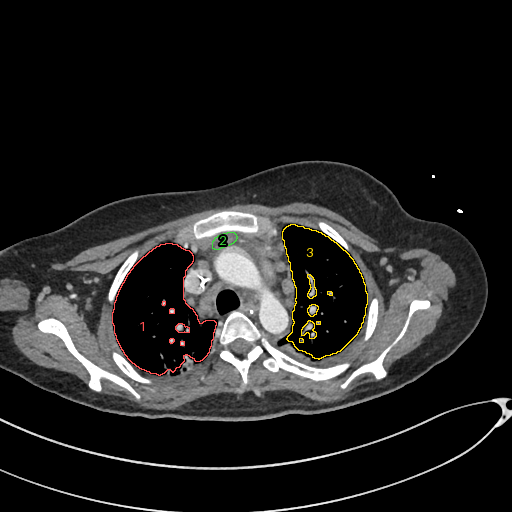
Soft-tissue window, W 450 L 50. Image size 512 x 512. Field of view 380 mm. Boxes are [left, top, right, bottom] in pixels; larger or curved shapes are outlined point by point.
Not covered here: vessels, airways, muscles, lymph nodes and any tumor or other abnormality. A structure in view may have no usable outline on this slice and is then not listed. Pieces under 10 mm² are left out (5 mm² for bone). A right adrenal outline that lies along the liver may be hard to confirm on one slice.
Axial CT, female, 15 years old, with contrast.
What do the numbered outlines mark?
1: right lung
2: thymus
3: left lung
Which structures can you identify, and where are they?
Right lung: outline 165,243 177,244 192,253 193,261 183,278 183,298 200,323 214,320 216,325 209,352 202,360 195,361 186,354 173,372 168,369 158,375 139,368 124,354 114,333 112,312 118,291 133,266 153,248 with a hole 179,323 189,331 179,332 175,328
Thymus: outline 227,232 234,232 237,236 236,240 233,243 219,249 212,248 212,241 214,238 220,234
Spinal canal: outline 236,338 243,338 248,342 249,348 246,353 236,354 232,351 231,342
Esophagus: outline 245,301 250,301 257,307 257,313 255,317 249,317 241,310 241,306
Left lung: outline 290,224 321,232 345,250 359,269 367,293 365,315 357,334 340,351 319,359 298,350 286,339 292,331 292,311 296,302 296,288 282,239 283,229 with a hole 308,274 313,278 316,290 311,298 307,295 311,287 with a hole 312,304 318,308 311,316 307,309 with a hole 309,320 314,324 312,330 316,335 313,338 308,332 301,334
Bones: outline 50,318 55,319 64,325 74,347 82,356 104,371 121,378 139,395 139,397 136,397 128,389 106,377 101,377 99,379 101,387 99,390 91,388 89,386 91,378 90,373 85,366 70,352 63,340 55,334 43,332 38,327 38,324 41,321; outline 135,252 137,253 135,261 124,275 113,298 111,300 109,299 110,288 117,273 125,261; outline 114,353 119,354 142,378 148,380 148,382 137,381 124,373 115,362 113,358; outline 223,211 251,214 256,218 257,230 253,232 245,232 239,230 224,230 219,231 210,236 204,236 199,238 196,237 194,233 194,225 197,222; outline 256,346 259,346 262,352 250,363 247,371 247,382 244,383 242,375 237,368 230,362 223,359 220,356 220,354 223,351 228,351 236,359 242,361 248,358 247,355; outline 234,312 239,312 243,314 254,325 259,333 259,336 257,336 251,341 243,337 236,337 230,342 225,344 222,343 221,333 224,324 228,317; outline 262,339 264,339 273,348 280,351 293,360 313,368 326,369 342,364 348,365 344,370 338,374 325,380 314,380 288,371 281,367 279,367 277,371 272,371 263,364 265,360 270,359 273,356 266,348; outline 321,222 328,225 337,232 344,240 347,247 346,248 323,231 319,225; outline 414,300 427,300 430,303 430,305 425,309 417,309 409,317 409,321 403,335 397,343 387,351 382,361 382,367 386,373 385,375 383,377 377,378 372,372 366,371 355,376 343,388 341,386 342,384 356,370 363,365 375,361 383,351 398,337 408,318 410,304; outline 374,299 377,301 378,306 377,320 374,330 371,335 366,339 365,337 369,308
Skin surface: outline 303,161 338,162 363,170 386,186 411,215 454,229 477,253 487,284 481,317 455,351 419,378 375,399 326,413 292,413 257,421 206,421 169,417 150,419 99,411 59,397 0,368 1,249 58,230 118,200 146,194 215,188 270,168